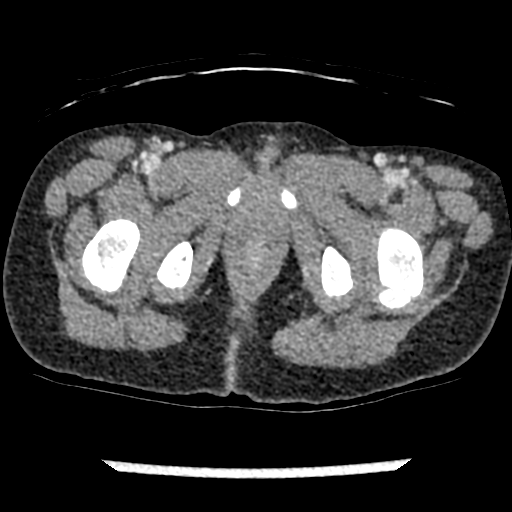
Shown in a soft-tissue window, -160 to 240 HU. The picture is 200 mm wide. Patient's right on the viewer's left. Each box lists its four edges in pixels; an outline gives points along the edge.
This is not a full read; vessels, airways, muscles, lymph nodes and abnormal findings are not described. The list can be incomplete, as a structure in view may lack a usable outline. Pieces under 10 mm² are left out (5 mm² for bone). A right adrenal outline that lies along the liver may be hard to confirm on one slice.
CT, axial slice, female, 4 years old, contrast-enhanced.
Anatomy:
[{"structure": "rectum", "location": ["left=240, top=234, right=269, bottom=283"]},
{"structure": "right proximal femur", "location": ["outline (117, 220) (128, 220) (133, 223) (138, 229) (138, 240) (118, 286) (113, 290) (108, 290) (95, 285) (89, 279) (84, 269) (83, 257) (87, 246) (96, 234) (106, 224)"]},
{"structure": "left proximal femur", "location": ["outline (391, 229) (399, 230) (411, 237) (417, 244) (421, 255) (422, 286) (418, 293) (411, 295) (405, 304) (397, 307) (388, 306) (379, 298) (381, 292) (390, 288) (381, 280) (378, 249) (383, 233)"]},
{"structure": "other bones", "location": ["left=157, top=242, right=192, bottom=288", "left=227, top=188, right=240, bottom=205", "left=281, top=189, right=296, bottom=208", "left=321, top=247, right=352, bottom=296"]},
{"structure": "outer skin contour", "location": ["outline (249, 121) (306, 123) (361, 144) (436, 148) (473, 160) (494, 175) (510, 204) (507, 209) (511, 240) (510, 292) (486, 338) (465, 362) (443, 375) (356, 399) (316, 405) (280, 405) (257, 402) (245, 394) (234, 392) (227, 397) (209, 397) (201, 392) (170, 396) (91, 381) (52, 371) (25, 351) (7, 317) (1, 249) (24, 188) (41, 159) (65, 138) (104, 125) (152, 123) (191, 132) (207, 132)"]}]